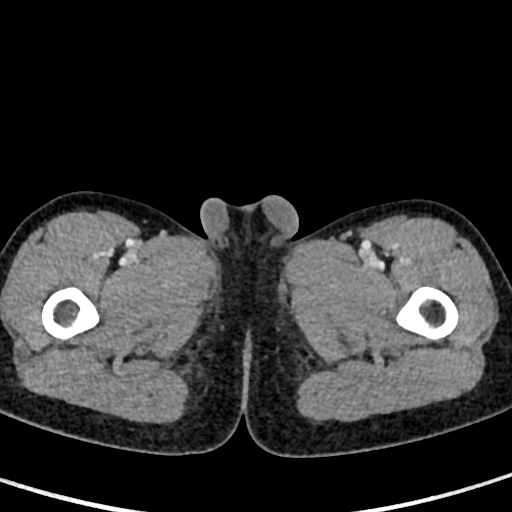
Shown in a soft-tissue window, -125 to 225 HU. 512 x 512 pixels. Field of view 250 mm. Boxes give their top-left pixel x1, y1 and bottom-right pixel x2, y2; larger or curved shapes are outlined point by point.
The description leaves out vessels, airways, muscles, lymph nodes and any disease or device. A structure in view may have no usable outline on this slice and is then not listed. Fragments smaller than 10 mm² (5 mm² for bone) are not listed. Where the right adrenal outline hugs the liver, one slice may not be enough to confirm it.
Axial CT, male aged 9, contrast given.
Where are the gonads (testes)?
At x1=201 y1=198 x2=228 y2=232; x1=262 y1=196 x2=297 y2=235.
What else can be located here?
Bones: x1=42 y1=287 x2=98 y2=339; x1=396 y1=287 x2=458 y2=339
Skin surface: outline [72, 192, 122, 196, 151, 206, 188, 225, 198, 219, 199, 206, 209, 196, 234, 203, 270, 196, 282, 198, 292, 206, 300, 223, 307, 229, 321, 227, 362, 208, 398, 200, 430, 200, 448, 206, 477, 228, 510, 275, 510, 411, 413, 443, 313, 458, 276, 455, 243, 433, 234, 435, 214, 449, 193, 455, 137, 453, 63, 437, 3, 417, 0, 413, 1, 243, 37, 208]